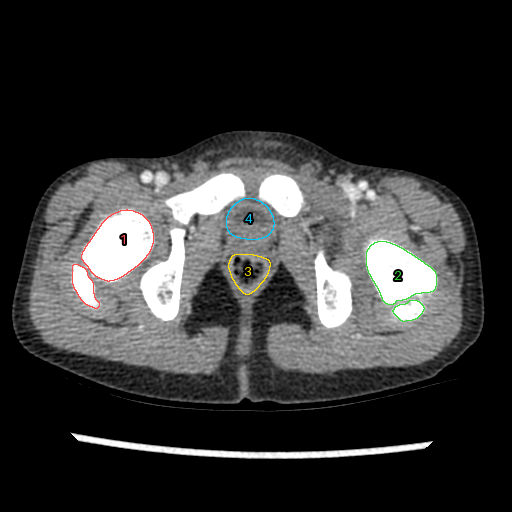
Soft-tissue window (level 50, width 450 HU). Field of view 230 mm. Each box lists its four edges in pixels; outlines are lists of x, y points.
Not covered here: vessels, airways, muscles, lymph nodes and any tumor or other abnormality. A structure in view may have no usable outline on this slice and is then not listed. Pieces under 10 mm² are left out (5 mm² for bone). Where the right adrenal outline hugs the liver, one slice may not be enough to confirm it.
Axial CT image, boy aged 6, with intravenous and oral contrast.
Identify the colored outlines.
1: right proximal femur
2: left proximal femur
3: rectum
4: urinary bladder
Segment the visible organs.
The urinary bladder is at outline (243, 198) (254, 198) (259, 200) (270, 210) (273, 216) (274, 225) (273, 229) (267, 236) (258, 239) (246, 239) (236, 237) (227, 230) (226, 216) (228, 211) (236, 202); 3.3 cm². Rectum: outline (234, 254) (253, 254) (266, 258) (270, 262) (269, 270) (266, 277) (259, 286) (249, 294) (243, 293) (231, 277) (228, 263) (231, 256); 2.6 cm². The prostate is at left=238, top=241, right=260, bottom=252. The right proximal femur is at outline (73, 264) (78, 264) (86, 269) (88, 276) (93, 282) (94, 296) (99, 302) (99, 306) (97, 308) (85, 304) (80, 299) (74, 289) (72, 284); outline (126, 209) (142, 214) (149, 221) (153, 232) (153, 243) (149, 253) (137, 266) (123, 276) (107, 281) (90, 271) (81, 259) (81, 254) (101, 223) (111, 214); 8.8 cm². Left proximal femur: outline (377, 241) (395, 244) (430, 266) (436, 273) (435, 289) (430, 292) (416, 293) (406, 299) (397, 300) (393, 304) (385, 303) (366, 266) (366, 251) (371, 244); outline (409, 300) (419, 301) (423, 305) (424, 309) (417, 318) (402, 321) (393, 313) (392, 310) (395, 306) (399, 304) (404, 304); 7.2 cm². Other bones: left=101, top=213, right=108, bottom=219; outline (174, 228) (184, 230) (184, 264) (180, 284) (180, 299) (178, 312) (175, 317) (171, 320) (163, 320) (151, 311) (143, 296) (140, 282) (142, 276) (151, 267) (164, 262) (169, 257) (172, 250) (170, 231); outline (222, 173) (233, 174) (241, 180) (244, 189) (242, 196) (233, 199) (215, 213) (201, 214) (195, 212) (185, 224) (174, 218) (172, 209) (166, 204) (166, 200) (191, 191); outline (275, 174) (284, 175) (291, 178) (297, 185) (302, 195) (301, 207) (294, 216) (282, 215) (271, 204) (260, 198) (259, 196) (259, 188) (262, 182) (267, 177); outline (319, 252) (322, 253) (326, 264) (332, 270) (339, 271) (346, 275) (351, 284) (350, 314) (344, 322) (330, 328) (326, 327) (320, 321) (317, 312) (317, 287) (314, 261). The skin surface is at outline (244, 130) (292, 134) (353, 162) (420, 174) (444, 185) (462, 201) (477, 237) (484, 311) (477, 337) (455, 361) (417, 383) (349, 399) (305, 404) (204, 404) (153, 399) (112, 389) (56, 367) (24, 347) (12, 319) (14, 291) (35, 210) (58, 177) (93, 160) (162, 156) (221, 133).